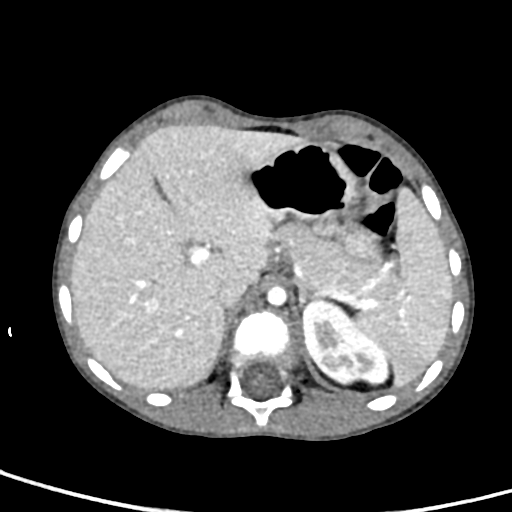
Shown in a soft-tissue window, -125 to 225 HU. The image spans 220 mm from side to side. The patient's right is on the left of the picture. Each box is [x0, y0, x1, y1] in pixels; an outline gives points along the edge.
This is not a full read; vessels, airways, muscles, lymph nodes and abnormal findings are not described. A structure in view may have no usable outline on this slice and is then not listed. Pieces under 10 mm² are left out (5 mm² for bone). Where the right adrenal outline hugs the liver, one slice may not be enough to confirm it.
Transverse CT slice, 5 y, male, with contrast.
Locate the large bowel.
Outline 342,142 362,144 380,150 400,168 405,176 405,180 394,195 395,220 385,239 379,239 367,229 354,228 354,222 364,208 365,200 362,192 344,170 334,150 333,145.
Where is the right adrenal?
At [233, 300, 245, 315].
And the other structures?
- Liver: outline 176,125 214,125 232,130 275,132 303,139 278,151 245,174 252,195 271,222 267,258 254,285 238,281 219,290 217,297 224,314 223,336 210,372 199,381 183,387 143,389 119,379 88,349 74,308 72,267 86,216 98,193 147,136
- Vertebral canal: [244, 364, 279, 399]
- Stomach: outline 311,142 323,144 337,160 349,185 347,208 341,213 311,219 291,213 270,213 254,195 248,183 248,173 285,150; [343, 230, 382, 263]
- Pancreas: outline 293,220 302,222 318,238 339,245 359,262 380,265 396,255 406,291 402,310 389,320 368,317 354,319 359,311 376,308 378,302 373,297 351,295 329,286 318,289 307,286 301,266 277,238 278,228
- Left adrenal: [294, 279, 306, 304]
- Left kidney: outline 314,300 323,300 340,308 350,322 380,350 388,365 388,374 383,382 371,383 359,378 350,383 341,383 317,365 308,351 303,333 304,308
- Small bowel: [312, 215, 351, 240]
- Spleen: outline 403,188 420,202 443,245 450,272 451,309 447,332 436,355 417,377 398,386 387,355 362,330 358,320 392,321 408,303 397,244 398,196
- Bone: [59, 286, 71, 321]; [68, 216, 81, 241]; [88, 360, 119, 389]; [100, 148, 129, 178]; [148, 393, 169, 405]; outline 233,375 236,376 241,390 241,394 245,398 248,398 256,402 265,402 273,398 279,397 283,391 286,388 288,388 290,391 289,398 291,402 286,406 274,408 269,413 266,422 263,425 260,425 257,423 256,418 249,411 241,406 235,405 232,402 232,397 229,394 229,392 232,385; [235, 312, 287, 355]; [368, 396, 395, 409]; [417, 361, 441, 390]; [422, 186, 440, 218]; [449, 250, 460, 274]; [452, 302, 463, 331]
- Body surface (skin): outline 189,95 216,98 268,116 293,116 325,110 357,112 395,132 425,162 441,187 465,239 474,288 473,320 463,355 446,384 426,404 394,423 339,440 206,438 175,433 136,417 102,395 81,375 63,343 52,301 53,260 64,215 98,157 124,128 155,106